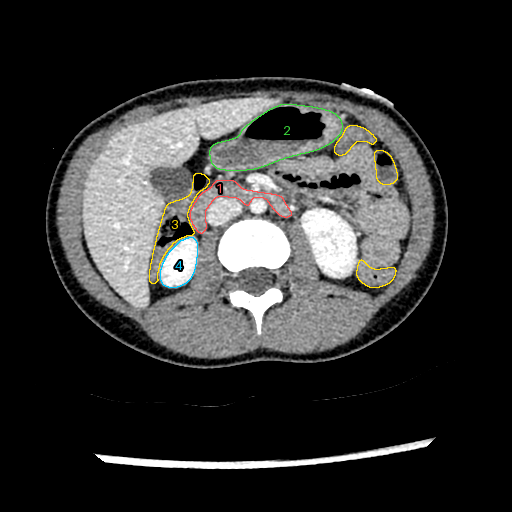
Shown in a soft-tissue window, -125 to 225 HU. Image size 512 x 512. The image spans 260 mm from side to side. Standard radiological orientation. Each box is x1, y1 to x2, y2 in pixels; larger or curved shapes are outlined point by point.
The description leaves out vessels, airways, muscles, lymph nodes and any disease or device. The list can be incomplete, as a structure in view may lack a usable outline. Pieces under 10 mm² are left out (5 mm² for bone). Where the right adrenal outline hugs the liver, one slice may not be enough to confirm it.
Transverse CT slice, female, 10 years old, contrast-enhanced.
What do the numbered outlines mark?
1: duodenum
2: stomach
3: large intestine
4: right kidney
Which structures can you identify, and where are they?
- Liver: outline [240, 98, 278, 101, 225, 135, 209, 140, 202, 137, 197, 149, 183, 164, 158, 164, 149, 171, 149, 186, 163, 200, 163, 207, 146, 271, 148, 304, 143, 308, 133, 306, 111, 286, 88, 247, 83, 223, 83, 194, 90, 167, 109, 139, 122, 128, 171, 110]; 38.3 cm²
- Gallbladder: outline [159, 166, 176, 167, 186, 171, 190, 177, 190, 187, 188, 192, 185, 195, 178, 198, 168, 198, 160, 194, 151, 185, 149, 179, 151, 172]; 2.8 cm²
- Large intestine: outline [195, 173, 204, 174, 209, 179, 209, 183, 196, 195, 187, 213, 194, 233, 182, 237, 172, 244, 159, 264, 157, 273, 158, 280, 155, 283, 151, 283, 149, 281, 150, 263, 164, 209, 168, 203, 181, 199, 190, 193, 193, 175]; outline [349, 125, 357, 125, 365, 128, 373, 134, 376, 138, 376, 141, 373, 144, 366, 141, 357, 141, 345, 154, 338, 155, 334, 152, 334, 146, 342, 135, 345, 128]; outline [361, 259, 370, 267, 375, 269, 394, 267, 396, 271, 393, 279, 389, 283, 379, 287, 369, 287, 365, 285, 358, 279, 356, 275, 357, 265, 359, 260]; outline [376, 150, 383, 150, 391, 156, 397, 172, 397, 179, 393, 183, 382, 184, 377, 180, 374, 161, 374, 152]; 10.8 cm²
- Right kidney: outline [188, 237, 193, 237, 197, 242, 197, 257, 194, 272, 191, 278, 180, 286, 165, 286, 160, 280, 160, 269, 162, 263, 168, 252, 180, 240]; 3.7 cm²
- Duodenum: outline [216, 180, 233, 180, 242, 188, 247, 190, 279, 195, 283, 198, 291, 211, 291, 215, 287, 217, 279, 215, 267, 200, 262, 197, 254, 197, 249, 204, 246, 205, 235, 197, 218, 196, 211, 202, 205, 211, 206, 228, 202, 233, 200, 233, 192, 224, 189, 215, 190, 210, 198, 196, 209, 188]; 4.6 cm²
- Stomach: outline [280, 104, 329, 110, 340, 118, 341, 132, 332, 142, 319, 149, 254, 169, 225, 170, 211, 163, 209, 150, 213, 144, 236, 137, 252, 120]; 14.4 cm²
- Spinal canal: outline [253, 268, 259, 268, 269, 275, 269, 286, 263, 292, 254, 293, 247, 291, 243, 287, 242, 279, 244, 274, 248, 270]
- Small intestine: outline [362, 143, 371, 149, 375, 181, 381, 186, 393, 186, 410, 215, 407, 234, 399, 239, 399, 256, 386, 266, 375, 267, 362, 257, 361, 245, 367, 235, 356, 229, 340, 210, 356, 214, 362, 205, 355, 197, 344, 194, 337, 199, 297, 193, 279, 185, 268, 173, 271, 166, 286, 159, 299, 161, 319, 155, 341, 158]; 19.2 cm²
- Left kidney: outline [316, 207, 326, 208, 339, 214, 353, 231, 356, 241, 356, 262, 352, 273, 345, 278, 332, 278, 320, 269, 306, 237, 302, 225, 302, 216, 306, 210]; 7.5 cm²
- Bones: outline [252, 219, 265, 220, 278, 227, 289, 244, 289, 255, 277, 268, 262, 265, 246, 267, 236, 272, 231, 271, 222, 264, 218, 257, 220, 240, 232, 225]; outline [270, 288, 278, 289, 282, 294, 282, 299, 279, 302, 272, 304, 264, 311, 261, 320, 260, 333, 258, 333, 256, 321, 253, 314, 247, 308, 235, 306, 230, 300, 230, 293, 241, 290, 254, 297, 258, 297]
- Skin surface: outline [263, 76, 309, 78, 366, 88, 387, 99, 408, 121, 429, 151, 445, 192, 447, 235, 435, 278, 418, 305, 394, 329, 366, 347, 335, 359, 188, 367, 141, 353, 93, 323, 72, 300, 58, 276, 48, 247, 45, 220, 56, 166, 69, 143, 86, 125, 140, 94, 192, 80]